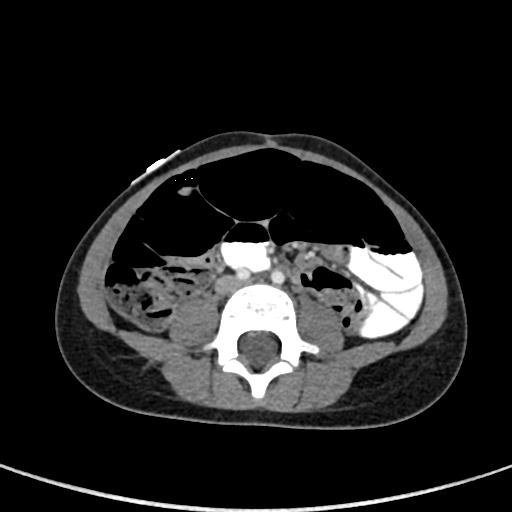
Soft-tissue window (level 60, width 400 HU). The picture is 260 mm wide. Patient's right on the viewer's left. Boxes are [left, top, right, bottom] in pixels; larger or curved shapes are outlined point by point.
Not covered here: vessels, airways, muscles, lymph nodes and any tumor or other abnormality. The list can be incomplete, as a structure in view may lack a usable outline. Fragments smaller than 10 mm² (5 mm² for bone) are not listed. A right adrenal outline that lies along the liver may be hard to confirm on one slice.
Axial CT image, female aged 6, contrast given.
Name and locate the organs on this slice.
Small intestine: outline 238,222 261,224 265,227 269,238 269,244 266,251 270,259 270,266 267,269 252,272 244,267 231,267 225,263 220,247 227,234; outline 386,204 395,212 417,256 424,286 423,298 416,315 397,331 382,337 364,337 360,329 366,320 367,306 356,285 372,293 375,290 327,258 322,249 362,240 372,230; 23.1 cm². Large intestine at outline 262,147 281,148 303,158 329,164 368,184 383,202 371,228 360,239 350,243 293,241 278,247 272,243 263,223 235,217 215,247 214,279 179,306 165,329 147,331 114,311 103,289 105,267 116,238 142,200 163,180 180,170 190,166 197,169 210,160; outline 321,264 331,265 341,271 352,282 363,300 365,306 363,321 351,335 345,332 338,317 330,308 301,288 292,277 292,268 308,269; 73.6 cm². Bones at outline 257,284 274,287 287,295 293,307 300,339 316,348 315,352 303,350 290,371 272,378 260,397 253,395 249,382 242,375 224,370 214,347 205,348 216,338 222,313 230,298 240,289 with a hole 252,329 272,331 282,342 281,360 263,374 251,374 236,359 238,337. The skin surface is at outline 227,132 307,134 329,140 363,162 403,196 431,226 459,280 467,336 457,374 446,391 429,407 397,423 362,429 202,423 123,409 95,395 71,372 58,346 55,309 62,275 81,238 104,209 154,163 196,142.